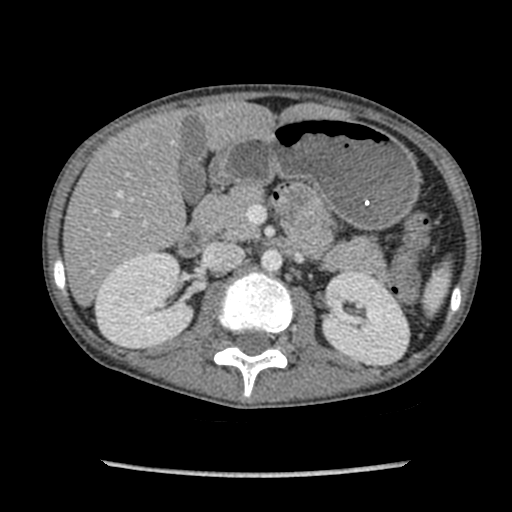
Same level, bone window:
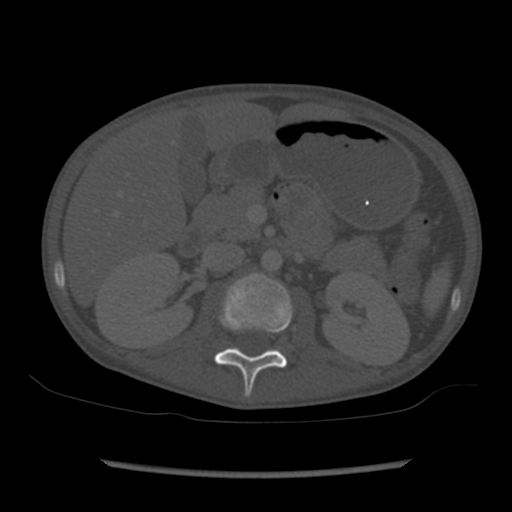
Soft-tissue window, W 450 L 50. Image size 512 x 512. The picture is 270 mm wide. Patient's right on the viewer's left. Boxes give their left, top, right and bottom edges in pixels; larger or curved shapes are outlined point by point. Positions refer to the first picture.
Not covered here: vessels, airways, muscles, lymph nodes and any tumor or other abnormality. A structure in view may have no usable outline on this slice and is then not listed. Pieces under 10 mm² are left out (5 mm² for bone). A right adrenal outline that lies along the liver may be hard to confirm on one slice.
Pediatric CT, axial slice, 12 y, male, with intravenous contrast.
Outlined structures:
| Label | Position |
|---|---|
| Spinal canal | left=237, top=332, right=267, bottom=354 |
| Liver | outline (242, 101) (265, 106) (273, 115) (298, 104) (313, 103) (340, 109) (349, 116) (345, 119) (329, 115) (292, 118) (266, 132) (244, 135) (215, 148) (211, 145) (205, 116) (195, 109) (184, 111) (176, 126) (177, 183) (185, 214) (179, 237) (168, 247) (145, 249) (122, 258) (98, 284) (93, 299) (86, 305) (78, 303) (66, 277) (63, 230) (72, 193) (93, 155) (114, 135) (157, 112) |
| Gallbladder | left=177, top=112, right=207, bottom=206 |
| Spleen | outline (448, 253) (452, 255) (452, 274) (450, 285) (445, 299) (439, 310) (434, 316) (428, 318) (422, 311) (422, 297) (424, 290) (433, 272) |
| Stomach | outline (299, 118) (362, 122) (386, 132) (402, 144) (419, 172) (419, 191) (410, 212) (388, 227) (367, 230) (342, 219) (310, 179) (283, 178) (277, 174) (270, 183) (251, 185) (236, 183) (224, 175) (222, 161) (230, 144) (244, 137) (267, 134) (280, 124) |
| Pancreas | outline (237, 185) (257, 186) (265, 190) (263, 200) (252, 202) (245, 209) (246, 218) (260, 227) (260, 234) (256, 239) (247, 242) (213, 239) (199, 221) (192, 220) (192, 216) (207, 194) (212, 192) (222, 195); left=322, top=235, right=388, bottom=279 |
| Duodenum | left=178, top=223, right=206, bottom=257; outline (218, 154) (220, 155) (220, 173) (229, 182) (228, 185) (222, 187) (217, 187) (212, 183) (209, 172) (209, 165); outline (277, 237) (281, 237) (288, 240) (294, 247) (295, 251) (290, 257) (286, 257) (277, 245) (273, 245) (264, 249) (260, 247) (260, 244) (262, 242) |
| Small intestine | outline (290, 181) (306, 184) (313, 188) (331, 213) (332, 243) (325, 252) (316, 257) (302, 254) (284, 230) (272, 208) (272, 191) (279, 184) |
| Large intestine | left=390, top=211, right=430, bottom=304 |
| Right kidney | outline (145, 252) (162, 252) (175, 258) (180, 272) (174, 297) (188, 302) (193, 307) (193, 315) (189, 323) (167, 341) (145, 348) (122, 347) (101, 332) (95, 314) (96, 296) (106, 277) (119, 263) |
| Left kidney | outline (349, 272) (367, 274) (383, 284) (407, 320) (410, 332) (407, 347) (393, 363) (369, 365) (356, 361) (336, 350) (324, 336) (322, 319) (327, 313) (324, 304) (326, 286) (334, 277) |
| Bones | left=54, top=261, right=64, bottom=288; outline (230, 347) (236, 347) (247, 356) (256, 356) (268, 349) (277, 349) (284, 355) (287, 363) (282, 368) (271, 366) (261, 369) (256, 374) (251, 391) (247, 396) (244, 394) (244, 377) (241, 370) (234, 365) (218, 364) (214, 360) (214, 356) (218, 352); outline (252, 273) (263, 274) (278, 282) (286, 290) (292, 311) (290, 321) (284, 329) (278, 332) (267, 331) (255, 326) (232, 329) (221, 322) (220, 316) (223, 313) (223, 303) (228, 288) (237, 280); left=451, top=288, right=460, bottom=310 |
| Skin surface | outline (265, 83) (332, 88) (381, 104) (436, 139) (454, 158) (467, 180) (477, 209) (481, 235) (480, 267) (471, 305) (461, 326) (440, 354) (420, 373) (396, 387) (363, 397) (314, 405) (266, 409) (227, 407) (147, 383) (102, 365) (75, 341) (54, 308) (44, 277) (42, 231) (52, 188) (73, 152) (109, 122) (163, 96) (206, 86) |